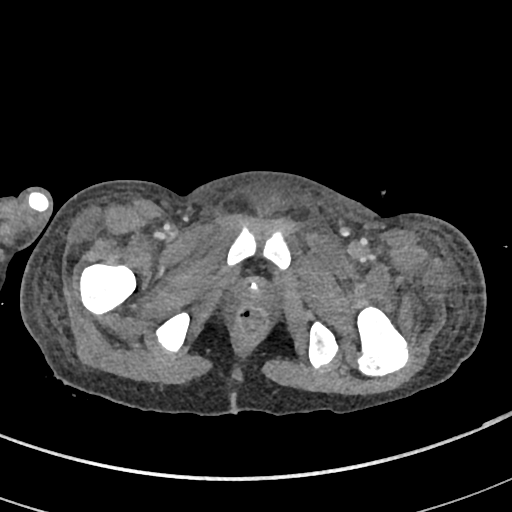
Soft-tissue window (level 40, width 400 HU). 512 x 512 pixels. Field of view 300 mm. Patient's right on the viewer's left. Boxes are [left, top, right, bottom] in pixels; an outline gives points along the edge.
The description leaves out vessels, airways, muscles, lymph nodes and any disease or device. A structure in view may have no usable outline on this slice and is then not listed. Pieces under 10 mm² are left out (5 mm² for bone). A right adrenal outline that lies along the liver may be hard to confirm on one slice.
Axial CT, female aged 10, with contrast.
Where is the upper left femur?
Outline 367,306 376,307 383,311 407,342 407,362 401,369 393,373 371,377 364,375 358,368 357,359 362,349 357,328 357,317 360,311.
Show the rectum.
Outline 244,303 260,305 267,316 267,324 263,332 257,337 242,337 236,329 236,311 239,305.
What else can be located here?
Upper right femur: outline 97,263 125,265 132,271 136,282 135,289 128,298 115,308 100,315 96,315 84,307 80,293 80,279 83,269 86,266
Remaining bones: [29, 192, 48, 211]; outline 181,313 185,313 188,315 189,322 183,342 176,351 171,351 166,349 161,344 158,340 156,331 169,319; outline 244,228 246,228 253,236 255,242 254,252 251,255 246,256 230,265 227,262 228,253 230,248; outline 276,232 280,233 290,255 289,265 284,269 282,269 264,255 264,248 266,242; outline 316,322 319,322 333,335 337,345 337,350 333,357 326,364 322,364 318,367 315,367 312,364 308,353 310,342 310,330 314,323
Body surface (skin): outline 248,171 296,174 381,214 426,214 460,231 477,255 486,291 483,329 470,355 446,380 429,389 352,413 161,413 89,395 55,378 22,318 20,279 23,262 20,258 12,263 1,282 1,196 39,188 55,200 63,201 94,184 112,180 152,182 183,193 217,178